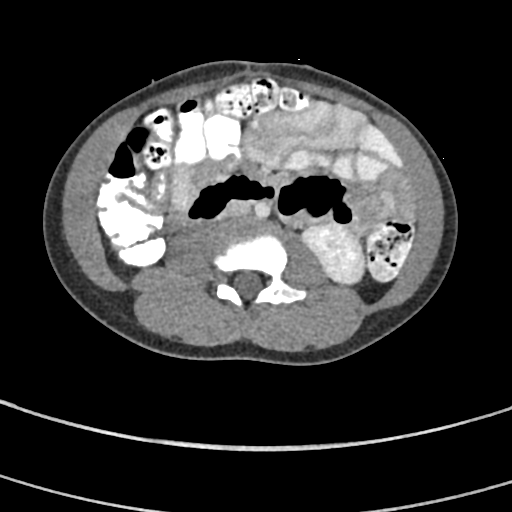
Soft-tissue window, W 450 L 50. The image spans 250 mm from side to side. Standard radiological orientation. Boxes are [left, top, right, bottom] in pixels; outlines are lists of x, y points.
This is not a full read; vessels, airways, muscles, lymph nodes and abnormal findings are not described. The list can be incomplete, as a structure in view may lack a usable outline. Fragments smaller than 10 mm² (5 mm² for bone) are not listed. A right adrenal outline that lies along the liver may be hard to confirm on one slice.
Axial CT, 4-year-old boy, with contrast.
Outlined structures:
Duodenum: outline 235,170 247,172 274,184 277,190 274,201 271,203 264,201 234,201 229,204 224,214 217,219 203,222 186,219 184,215 194,194 202,186 224,179; 6.4 cm². Small intestine at outline 194,96 200,99 206,118 216,113 239,120 275,109 298,112 307,108 315,98 338,102 360,111 390,142 407,170 413,187 416,218 387,216 361,234 329,222 294,229 275,212 278,184 251,171 234,168 223,177 197,187 183,210 185,225 174,233 167,233 166,218 132,203 124,190 132,188 145,193 149,189 150,173 172,166 177,106; 56.1 cm². Large intestine: outline 164,105 170,107 175,118 171,165 151,169 144,191 132,186 122,189 129,203 165,220 165,251 162,257 153,265 137,267 122,260 106,238 97,216 97,196 122,137 137,121; outline 256,76 269,76 281,87 303,91 307,95 309,103 298,110 286,110 276,105 267,111 241,118 217,111 206,116 203,108 203,100 206,96 213,97 217,91 230,84 248,82; [366, 218, 414, 283]; 30.9 cm². Left kidney at outline 315,225 339,226 349,231 356,238 363,259 363,272 359,281 353,284 339,283 325,272 315,254 301,240 302,233 307,228; 6.2 cm². Bones at outline 261,236 271,236 280,243 286,254 286,262 280,273 280,279 290,288 304,291 305,296 303,298 288,303 282,301 277,304 257,302 256,299 259,293 272,282 273,277 270,274 259,269 245,268 225,271 215,263 215,260 219,256 224,256 232,245 251,241; [217, 284, 240, 305]. Skin surface at outline 223,60 303,64 363,88 392,106 415,126 447,174 456,204 457,234 453,256 440,285 407,321 346,357 313,365 285,365 248,360 185,359 157,353 122,337 89,314 68,293 52,267 44,241 44,201 52,175 72,142 103,111 147,84 192,66.